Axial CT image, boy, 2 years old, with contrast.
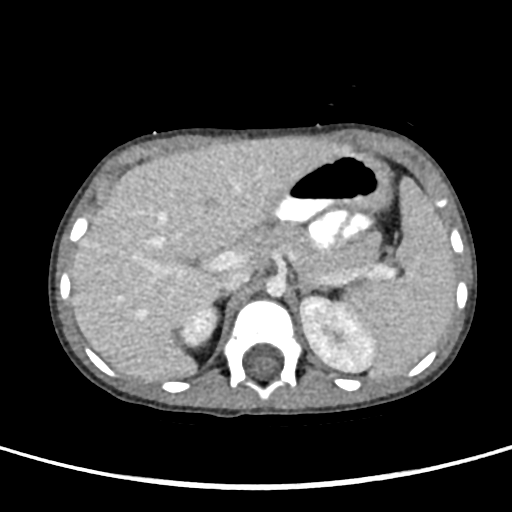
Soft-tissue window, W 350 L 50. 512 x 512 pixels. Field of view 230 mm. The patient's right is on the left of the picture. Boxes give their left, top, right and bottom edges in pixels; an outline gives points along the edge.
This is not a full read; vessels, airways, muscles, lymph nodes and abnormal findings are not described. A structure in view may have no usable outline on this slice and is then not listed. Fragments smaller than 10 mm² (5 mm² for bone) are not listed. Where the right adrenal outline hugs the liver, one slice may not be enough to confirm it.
Anatomy:
Liver at outline (276, 137) (321, 138) (347, 144) (353, 149) (316, 161) (288, 183) (273, 201) (264, 221) (262, 234) (270, 245) (267, 263) (256, 270) (236, 269) (228, 273) (212, 302) (186, 316) (170, 331) (175, 344) (195, 362) (195, 373) (171, 379) (149, 379) (111, 365) (91, 346) (78, 325) (72, 295) (72, 268) (84, 235) (114, 185) (130, 170) (165, 156) (216, 144). The right kidney is at outline (211, 306) (213, 306) (217, 310) (218, 318) (210, 337) (205, 342) (196, 346) (190, 346) (186, 344) (183, 341) (180, 334) (180, 329) (183, 322) (196, 312). Right adrenal: left=218, top=291, right=231, bottom=297. Vertebral canal at outline (261, 344) (268, 345) (276, 349) (282, 361) (281, 367) (277, 374) (267, 379) (257, 379) (252, 377) (247, 372) (245, 367) (245, 358) (247, 353) (253, 347). The pancreas is at outline (278, 224) (291, 224) (303, 228) (313, 243) (325, 251) (337, 248) (367, 232) (376, 231) (380, 235) (378, 256) (371, 264) (342, 276) (327, 279) (311, 277) (302, 270) (296, 256) (286, 246) (270, 240) (264, 234) (265, 230). Stomach at outline (350, 152) (374, 156) (387, 165) (393, 179) (393, 196) (387, 207) (368, 212) (332, 205) (300, 223) (282, 221) (274, 214) (273, 207) (279, 196) (305, 170) (324, 159). Left adrenal: left=299, top=283, right=319, bottom=295. Left kidney: outline (308, 296) (340, 300) (356, 312) (375, 344) (375, 356) (366, 369) (358, 372) (341, 371) (327, 364) (314, 352) (306, 338) (300, 317) (300, 304). Small bowel: outline (333, 207) (341, 207) (353, 212) (372, 214) (377, 220) (363, 233) (337, 246) (324, 249) (311, 237) (307, 226) (314, 218). Spleen at outline (404, 176) (410, 177) (428, 197) (447, 234) (454, 262) (454, 303) (445, 329) (416, 362) (393, 375) (372, 377) (369, 373) (377, 359) (376, 342) (362, 317) (342, 294) (349, 286) (390, 280) (404, 274) (396, 258) (403, 238) (399, 186). Bone at left=60, top=274, right=70, bottom=298; left=70, top=218, right=86, bottom=240; outline (87, 349) (96, 355) (109, 368) (113, 374) (110, 375) (101, 370) (90, 359) (86, 352); left=163, top=382, right=188, bottom=392; outline (257, 301) (274, 303) (286, 311) (291, 322) (291, 336) (300, 349) (293, 371) (295, 384) (284, 381) (264, 398) (249, 383) (265, 390) (273, 383) (280, 381) (285, 361) (283, 352) (266, 341) (251, 345) (241, 358) (245, 376) (235, 386) (231, 384) (232, 373) (225, 352) (226, 345) (233, 336) (239, 313) (248, 304); left=335, top=379, right=359, bottom=390; left=409, top=352, right=435, bottom=375; left=451, top=230, right=462, bottom=251; left=457, top=283, right=467, bottom=307. The body surface (skin) is at outline (330, 122) (372, 124) (409, 137) (441, 167) (461, 203) (475, 249) (477, 289) (471, 324) (448, 367) (425, 387) (390, 403) (342, 413) (299, 416) (218, 418) (166, 412) (124, 401) (88, 379) (67, 355) (56, 333) (50, 312) (48, 272) (59, 223) (96, 164) (124, 142) (163, 130).